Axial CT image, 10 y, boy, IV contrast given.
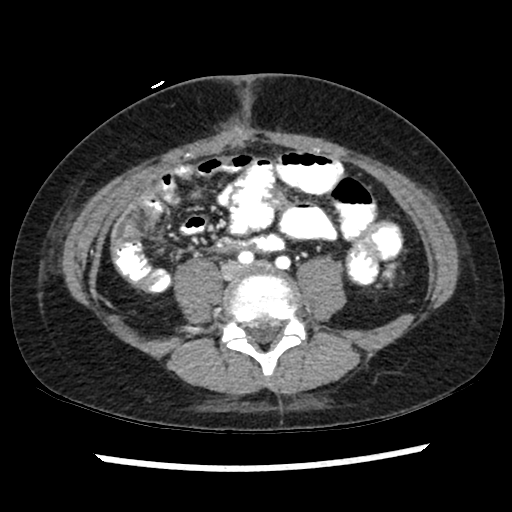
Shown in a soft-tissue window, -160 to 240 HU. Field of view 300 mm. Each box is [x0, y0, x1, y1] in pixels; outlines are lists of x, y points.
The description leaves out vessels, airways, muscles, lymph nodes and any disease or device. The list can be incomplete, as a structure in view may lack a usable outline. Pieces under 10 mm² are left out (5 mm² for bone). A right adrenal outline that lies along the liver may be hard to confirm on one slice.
Structures:
| Organ or tissue | Where |
|---|---|
| Small intestine | outline 136,240 141,242 151,267 154,270 162,267 169,273 171,282 168,288 164,291 159,293 142,291 136,288 116,268 113,259 113,247 121,242; outline 288,149 321,152 340,160 346,172 359,178 373,192 377,216 394,222 401,229 404,240 401,253 397,258 380,264 378,275 371,284 355,285 348,278 345,256 352,244 340,232 336,210 329,197 299,191 280,179 277,181 289,200 278,206 269,229 285,240 283,251 255,253 245,248 226,256 212,251 212,243 227,234 230,219 230,213 214,198 239,172 219,171 209,178 197,176 189,183 179,181 179,203 165,209 150,233 144,228 138,202 164,171 181,163 194,164 221,154 243,151 258,156 274,156; [177, 212, 208, 235] |
| Large intestine | [122, 222, 140, 240]; [277, 201, 337, 241]; outline 392,261 401,262 401,265 397,270 395,284 388,289 376,289 373,286 380,278 383,267 387,263 |
| Bones | outline 258,276 277,278 289,289 285,296 287,304 294,307 293,316 303,326 305,334 298,344 281,353 269,375 264,374 261,364 254,357 228,347 227,342 222,340 224,328 233,322 243,330 247,342 258,353 265,354 273,350 285,335 284,330 290,321 289,318 280,319 262,313 249,321 239,321 232,312 238,288 |
| Skin surface | outline 265,72 312,76 352,88 377,100 426,135 464,178 489,224 503,279 503,317 484,366 451,394 403,415 291,433 210,433 134,423 86,409 48,389 22,356 10,310 10,271 16,240 26,212 42,184 93,130 156,90 205,76 |